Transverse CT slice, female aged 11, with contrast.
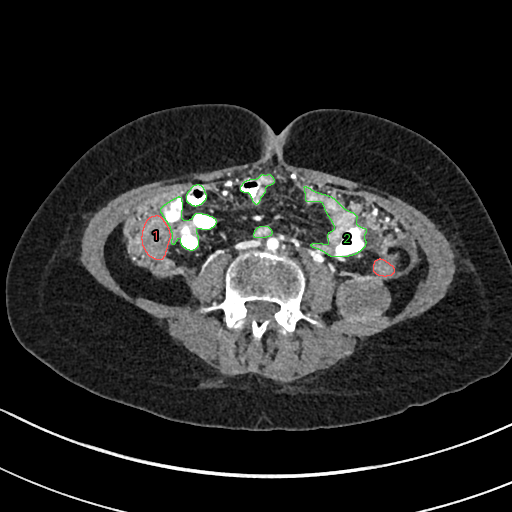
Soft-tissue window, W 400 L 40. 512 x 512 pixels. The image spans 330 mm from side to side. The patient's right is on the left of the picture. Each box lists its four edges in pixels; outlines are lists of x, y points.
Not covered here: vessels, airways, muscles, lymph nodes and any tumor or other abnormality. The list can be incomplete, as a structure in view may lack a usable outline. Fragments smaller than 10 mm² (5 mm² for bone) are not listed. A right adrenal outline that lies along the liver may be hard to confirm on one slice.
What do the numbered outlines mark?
1: large intestine
2: small intestine
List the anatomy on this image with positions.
Small intestine: outline (178, 196) (181, 197) (181, 217) (184, 220) (190, 219) (195, 213) (207, 214) (216, 220) (215, 225) (210, 229) (196, 229) (198, 236) (198, 246) (193, 250) (183, 247) (179, 238) (174, 244) (171, 243) (172, 233) (170, 227) (160, 212) (160, 208) (164, 204); left=186, top=184, right=206, bottom=206; outline (261, 174) (270, 174) (273, 177) (274, 182) (265, 188) (265, 192) (260, 198) (259, 202) (255, 204) (247, 192) (243, 192) (240, 190) (240, 186) (244, 181) (249, 179) (255, 179); left=253, top=226, right=272, bottom=237; outline (304, 186) (316, 192) (331, 196) (345, 209) (353, 212) (357, 216) (356, 223) (366, 229) (364, 235) (366, 243) (360, 251) (348, 256) (330, 256) (310, 245) (312, 243) (327, 244) (327, 234) (334, 226) (321, 202) (305, 200)
Large intestine: left=141, top=215, right=170, bottom=259; left=373, top=258, right=394, bottom=276
Skeleton: outline (252, 250) (278, 257) (286, 256) (298, 263) (305, 279) (299, 310) (317, 322) (316, 324) (301, 318) (291, 331) (286, 331) (275, 318) (280, 305) (268, 299) (247, 300) (244, 303) (245, 316) (231, 326) (227, 324) (225, 312) (220, 307) (204, 311) (214, 303) (221, 304) (224, 301) (229, 265) (241, 253); left=252, top=323, right=266, bottom=337
Outer skin contour: outline (195, 104) (239, 106) (274, 128) (282, 128) (313, 110) (353, 110) (395, 122) (434, 144) (469, 181) (510, 254) (510, 363) (455, 393) (389, 419) (344, 429) (295, 433) (203, 428) (163, 419) (86, 391) (33, 356) (14, 334) (6, 307) (8, 267) (26, 226) (65, 174) (103, 138) (147, 114)